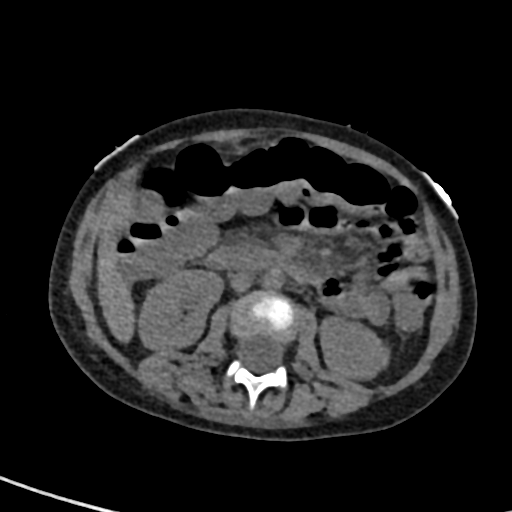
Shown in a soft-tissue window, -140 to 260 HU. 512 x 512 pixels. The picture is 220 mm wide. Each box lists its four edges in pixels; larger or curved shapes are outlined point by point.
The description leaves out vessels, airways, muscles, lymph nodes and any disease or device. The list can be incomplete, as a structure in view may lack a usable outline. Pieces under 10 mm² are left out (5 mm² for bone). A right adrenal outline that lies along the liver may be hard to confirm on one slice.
Pediatric CT, axial slice, girl aged 3.
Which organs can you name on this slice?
Vertebral canal, liver, gallbladder, duodenum, small bowel, large bowel, right kidney and left kidney.
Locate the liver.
Outline (126, 189) (130, 190) (129, 219) (112, 251) (113, 262) (128, 291) (134, 311) (131, 337) (127, 342) (122, 342) (115, 337) (110, 329) (102, 308) (97, 256) (108, 215) (119, 194).
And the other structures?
- Vertebral canal: left=239, top=334, right=281, bottom=372
- Gallbladder: left=131, top=191, right=163, bottom=220
- Duodenum: outline (230, 245) (254, 246) (275, 252) (309, 272) (312, 277) (307, 282) (302, 283) (295, 279) (287, 270) (277, 266) (268, 266) (260, 270) (238, 270) (211, 268) (205, 265) (204, 259) (208, 254) (218, 248)
- Small bowel: outline (157, 165) (168, 167) (177, 182) (187, 193) (184, 200) (176, 207) (168, 207) (165, 204) (163, 196) (158, 191) (152, 189) (145, 189) (138, 186) (140, 176) (152, 166); outline (288, 206) (334, 206) (359, 220) (384, 218) (397, 221) (415, 217) (429, 242) (433, 258) (432, 278) (409, 277) (405, 288) (394, 291) (390, 297) (391, 313) (383, 326) (328, 310) (320, 302) (314, 276) (307, 268) (251, 240) (252, 228) (256, 224) (270, 223) (279, 209)
- Large bowel: outline (286, 135) (304, 138) (394, 178) (416, 194) (416, 211) (389, 219) (382, 215) (356, 217) (335, 204) (283, 205) (262, 215) (240, 217) (229, 222) (222, 228) (220, 241) (191, 265) (131, 287) (127, 284) (114, 255) (124, 230) (133, 222) (157, 222) (180, 207) (189, 195) (173, 169) (174, 158) (180, 150) (195, 142) (206, 142) (229, 163); left=392, top=278, right=435, bottom=337
- Right kidney: outline (190, 269) (214, 272) (223, 282) (220, 296) (207, 312) (200, 337) (191, 345) (180, 349) (149, 349) (141, 341) (138, 330) (146, 296) (169, 275)
- Left kidney: outline (330, 315) (353, 320) (387, 341) (390, 348) (390, 359) (387, 367) (379, 375) (366, 380) (353, 379) (339, 375) (326, 365) (322, 354) (319, 329) (322, 321)
- Bone: outline (235, 362) (237, 362) (242, 368) (244, 368) (253, 376) (256, 377) (274, 373) (279, 368) (283, 368) (285, 371) (285, 383) (284, 385) (266, 386) (258, 393) (252, 405) (250, 403) (250, 394) (247, 387) (242, 382) (236, 381) (234, 376) (228, 373) (229, 368); left=255, top=299, right=291, bottom=327
- Body surface (skin): outline (232, 108) (275, 110) (354, 128) (403, 156) (431, 178) (449, 198) (463, 233) (475, 279) (475, 334) (467, 360) (456, 378) (435, 400) (410, 418) (378, 431) (301, 441) (259, 440) (209, 433) (150, 415) (115, 399) (81, 370) (62, 344) (49, 309) (50, 268) (64, 219) (93, 169) (112, 150) (136, 135) (185, 116)